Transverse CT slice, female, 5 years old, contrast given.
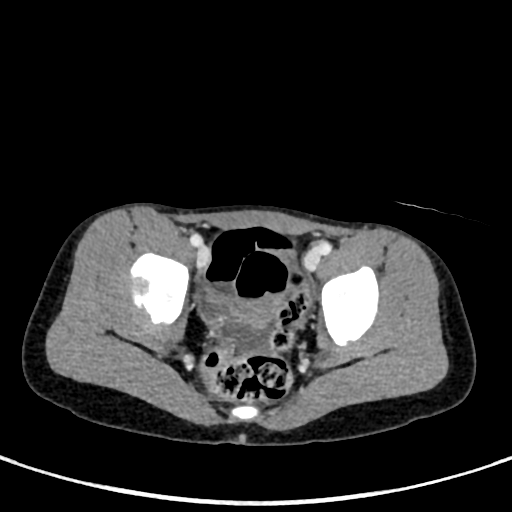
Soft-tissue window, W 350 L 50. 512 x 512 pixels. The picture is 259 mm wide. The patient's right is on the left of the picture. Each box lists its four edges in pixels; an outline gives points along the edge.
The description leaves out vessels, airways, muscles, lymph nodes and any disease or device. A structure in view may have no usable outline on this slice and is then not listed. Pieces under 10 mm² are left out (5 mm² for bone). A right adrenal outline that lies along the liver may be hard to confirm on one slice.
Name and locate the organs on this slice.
[{"structure": "rectum", "location": ["outline (226, 342) (231, 343) (241, 354) (262, 349) (286, 358) (293, 372) (293, 382) (286, 396) (271, 405) (252, 405) (227, 401) (209, 394) (204, 389) (200, 377) (199, 360) (210, 348)"]},
{"structure": "small intestine", "location": ["outline (256, 225) (268, 226) (289, 236) (300, 247) (302, 258) (300, 268) (288, 273) (287, 282) (291, 289) (275, 310) (267, 335) (268, 346) (242, 352) (229, 340) (213, 340) (204, 312) (200, 277) (208, 262) (211, 240) (217, 232)"]},
{"structure": "large intestine", "location": ["outline (293, 271) (300, 271) (305, 276) (310, 291) (310, 304) (293, 342) (287, 351) (282, 352) (270, 347) (269, 336) (275, 325) (278, 308) (288, 298) (292, 291) (292, 286) (289, 283) (289, 276)"]},
{"structure": "bones", "location": ["outline (145, 254) (155, 254) (168, 258) (181, 264) (187, 270) (187, 286) (181, 310) (176, 318) (169, 323) (154, 322) (146, 309) (141, 305) (137, 305) (134, 300) (137, 294) (142, 295) (148, 289) (148, 282) (131, 272) (136, 261)", "left=234, top=407, right=255, bottom=417", "outline (365, 266) (373, 272) (377, 283) (375, 315) (369, 327) (359, 337) (340, 345) (333, 339) (326, 326) (322, 306) (322, 290) (334, 278) (355, 272)"]},
{"structure": "skin surface", "location": ["outline (139, 202) (189, 208) (278, 206) (339, 220) (385, 224) (414, 236) (441, 258) (459, 292) (475, 348) (475, 375) (469, 392) (448, 411) (384, 434) (288, 449) (250, 449) (233, 445) (194, 447) (143, 439) (90, 423) (48, 402) (26, 380) (22, 368) (22, 343) (50, 266) (66, 238) (82, 221) (102, 210)"]}]